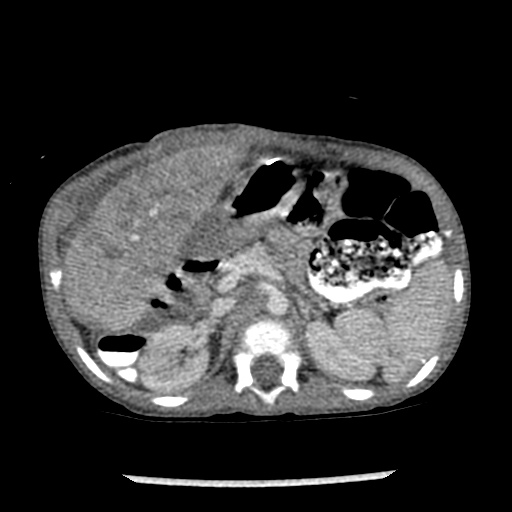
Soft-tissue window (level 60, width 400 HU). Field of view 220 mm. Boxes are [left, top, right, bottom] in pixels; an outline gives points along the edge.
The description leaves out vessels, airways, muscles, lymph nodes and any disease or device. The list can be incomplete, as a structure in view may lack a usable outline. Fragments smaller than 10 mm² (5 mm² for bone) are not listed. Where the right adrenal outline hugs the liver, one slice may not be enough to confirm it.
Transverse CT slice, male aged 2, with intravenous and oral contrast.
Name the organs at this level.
Spinal canal, liver, spleen, stomach, pancreas, small intestine, large intestine, left adrenal gland, right kidney and left kidney.
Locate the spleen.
Outline 431,260 443,261 449,269 449,305 443,326 428,354 400,381 390,383 372,363 335,333 333,323 342,312 356,307 387,312 410,285 417,270.
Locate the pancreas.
Outline 260,243 262,243 265,246 273,258 276,265 275,271 272,271 259,265 251,265 233,270 222,269 235,254 246,248.
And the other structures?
- Spinal canal: [250, 357, 281, 383]
- Liver: outline 232,142 245,144 243,161 220,196 192,229 150,295 142,315 126,327 107,331 78,321 64,298 64,263 72,242 99,201 128,176 160,158 201,146
- Stomach: outline 267,155 285,155 301,159 308,164 308,171 289,201 270,219 241,237 224,235 216,228 215,219 232,181 246,166
- Small intestine: outline 216,204 214,229 229,240 249,236 275,220 294,235 312,242 302,264 303,282 290,283 268,244 258,241 240,247 222,264 213,281 213,295 200,314 145,320 147,306 156,288 205,215
- Large intestine: [93, 331, 149, 384]; outline 353,164 384,167 407,176 434,199 441,214 442,255 418,266 409,283 384,311 359,304 340,305 317,296 305,276 306,259 315,241 285,226 278,218 315,166
- Left adrenal gland: [290, 291, 321, 319]
- Right kidney: outline 172,325 191,327 194,332 191,348 195,351 208,350 209,359 204,373 194,383 177,393 163,394 147,388 142,383 137,363 154,336 163,328
- Left kidney: outline 313,321 321,321 328,324 334,334 343,343 373,367 373,375 363,382 350,382 335,378 320,369 306,344 305,328 308,323
- Bones: [50, 271, 61, 286]; outline 78,348 81,348 87,354 105,376 109,379 108,381 99,377 87,366 80,356 77,349; [153, 396, 186, 406]; outline 259,322 272,322 285,330 288,334 288,343 285,345 283,351 285,353 294,353 299,358 295,371 297,389 294,390 288,385 284,386 271,402 266,401 253,389 264,394 269,394 283,385 281,380 284,372 283,361 277,354 270,351 264,351 253,356 249,365 252,382 239,391 236,390 239,374 235,357 241,352 248,352 249,347 244,340 246,331; [344, 389, 372, 399]; outline 434,356 436,356 437,359 434,366 428,374 417,383 409,386 408,384 410,381 415,377 424,364; [453, 270, 463, 301]
- Skin surface: outline 212,122 253,124 368,142 407,156 433,177 455,209 463,229 469,256 471,299 457,350 430,387 395,405 351,417 233,414 174,423 149,419 117,405 78,372 54,336 40,287 38,230 50,197 69,176 115,148 174,128